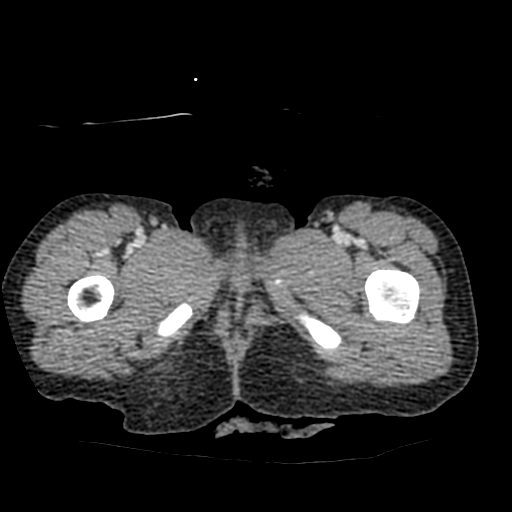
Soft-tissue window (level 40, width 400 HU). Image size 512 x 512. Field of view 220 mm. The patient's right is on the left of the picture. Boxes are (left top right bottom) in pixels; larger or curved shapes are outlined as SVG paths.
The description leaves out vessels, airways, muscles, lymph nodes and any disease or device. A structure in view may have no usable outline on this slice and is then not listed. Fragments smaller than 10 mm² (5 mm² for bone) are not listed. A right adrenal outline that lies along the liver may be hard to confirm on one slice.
Axial CT image, 4 y, girl, with intravenous and oral contrast.
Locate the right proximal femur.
Outline M92 275H102L109 281L113 288V297L106 314L102 318L83 320L78 318L71 309L68 303L67 293L73 283Z.
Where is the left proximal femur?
Outline M377 270L404 272L417 281L419 297L414 314L409 321L395 322L375 317L372 314L364 284L367 278Z.
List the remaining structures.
- Other bones: outline M184 303L191 308V315L173 333L169 335H161L158 332L160 323L175 309Z; outline M301 316L313 318L329 326L339 336V343L334 348H324L321 346L313 338L302 320Z
- Skin surface: outline M88 193L151 198L179 214H188L219 198H260L297 214L337 195L398 196L415 200L444 222L465 261L478 332L473 371L454 396L426 413L413 416L354 415L299 435L269 431L141 434L127 427L105 406L50 397L33 380L16 344L1 303V274L24 238L48 211L66 199Z